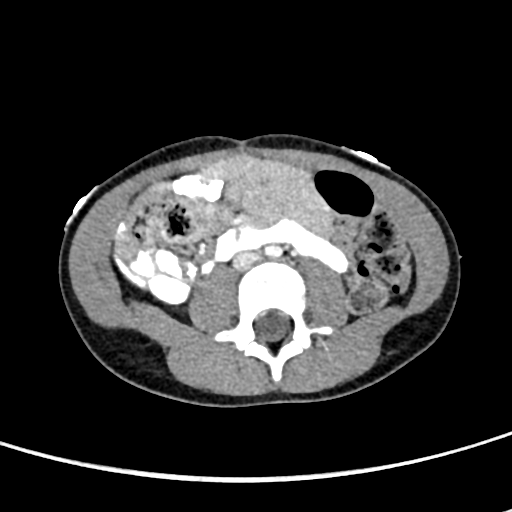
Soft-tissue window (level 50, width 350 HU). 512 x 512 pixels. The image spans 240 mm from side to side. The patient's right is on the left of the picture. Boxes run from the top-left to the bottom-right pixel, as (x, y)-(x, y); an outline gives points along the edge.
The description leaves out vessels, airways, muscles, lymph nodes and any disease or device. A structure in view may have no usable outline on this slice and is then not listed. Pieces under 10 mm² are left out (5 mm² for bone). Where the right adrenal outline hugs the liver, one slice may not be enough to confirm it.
CT, axial slice, 3-year-old girl, contrast given.
Anatomy:
| Structure | Location |
|---|---|
| Small intestine | outline (241, 153) (282, 162) (311, 173) (312, 186) (324, 205) (325, 238) (344, 254) (346, 269) (339, 273) (317, 258) (301, 256) (290, 243) (271, 242) (239, 251) (228, 262) (218, 263) (210, 272) (196, 279) (187, 299) (180, 304) (169, 304) (131, 283) (116, 263) (112, 243) (132, 199) (152, 184) (184, 176) with a hole (169, 190) (191, 197) (200, 195) (209, 201) (225, 199) (235, 203) (243, 209) (244, 221) (223, 235) (208, 240) (205, 252) (190, 259) (159, 247) (144, 248) (130, 235) (131, 219) (143, 202) |
| Large intestine | outline (167, 192) (188, 198) (201, 197) (211, 203) (224, 201) (238, 207) (242, 214) (235, 217) (230, 227) (217, 237) (188, 244) (141, 245) (132, 234) (134, 217) (147, 201); outline (318, 169) (339, 169) (363, 178) (405, 236) (411, 255) (408, 288) (403, 293) (392, 295) (378, 311) (353, 314) (345, 307) (348, 289) (342, 275) (349, 263) (346, 255) (330, 243) (326, 235) (326, 207) (312, 180) |
| Bones | outline (266, 263) (286, 266) (302, 280) (305, 289) (301, 317) (304, 325) (310, 330) (322, 327) (331, 329) (330, 333) (311, 332) (308, 347) (283, 363) (278, 380) (273, 378) (272, 369) (266, 361) (254, 355) (246, 355) (232, 340) (219, 341) (215, 338) (218, 333) (233, 330) (239, 324) (240, 283) (252, 268) with a hole (269, 307) (283, 310) (295, 322) (293, 339) (275, 358) (252, 340) (252, 320) (260, 311) |
| Skin surface | outline (264, 134) (305, 136) (368, 154) (412, 182) (436, 204) (449, 224) (459, 253) (459, 288) (447, 324) (429, 347) (395, 372) (361, 390) (324, 401) (207, 407) (162, 397) (128, 383) (91, 353) (64, 303) (58, 265) (70, 214) (80, 199) (96, 185) (163, 146) (199, 136) (251, 137) |